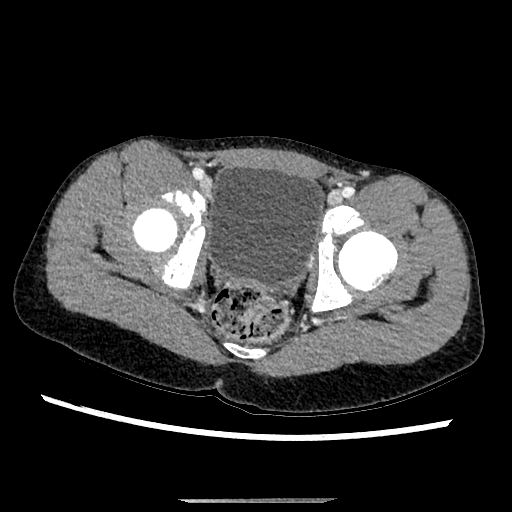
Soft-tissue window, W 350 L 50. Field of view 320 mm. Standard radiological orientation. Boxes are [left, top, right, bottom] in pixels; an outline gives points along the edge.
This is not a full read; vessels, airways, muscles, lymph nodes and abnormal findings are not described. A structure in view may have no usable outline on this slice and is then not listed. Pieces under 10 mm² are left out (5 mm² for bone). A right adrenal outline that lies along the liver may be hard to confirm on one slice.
Axial CT image, 10 y, boy, contrast-enhanced.
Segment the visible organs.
[{"structure": "head of the right femur", "location": ["outline 151,208 166,210 173,216 177,225 175,240 168,248 161,252 151,252 143,249 138,244 134,236 134,224 136,219 144,211"]},
{"structure": "bladder", "location": ["outline 226,165 280,169 307,176 320,186 323,208 315,246 304,272 295,282 272,288 235,281 224,277 212,264 207,250 208,220 215,177 218,170"]},
{"structure": "rectum", "location": ["outline 229,282 264,288 285,297 292,309 287,332 276,342 264,346 237,343 215,333 209,321 210,303 217,291"]},
{"structure": "head of the left femur", "location": ["outline 363,231 373,231 384,236 391,242 397,253 396,264 391,273 379,285 369,291 362,291 349,284 342,276 338,266 338,255 344,243 353,235"]},
{"structure": "remaining bones", "location": ["outline 177,191 186,194 192,203 195,201 192,195 194,191 204,199 204,209 200,209 199,212 201,219 200,225 203,227 205,233 192,277 189,284 184,288 171,286 165,283 162,278 164,267 178,252 180,244 194,221 193,215 191,213 186,215 176,203 175,196", "[164, 194, 171, 200]", "outline 226,343 236,344 246,349 260,349 263,350 265,353 255,358 241,357 229,350 224,345", "outline 341,205 354,209 358,214 357,216 363,221 361,225 344,233 331,231 331,242 334,246 333,269 341,284 351,296 351,301 337,308 314,311 312,306 317,289 319,270 318,245 324,240 326,235 322,230 323,219 329,210"]},
{"structure": "body surface (skin)", "location": ["outline 140,136 287,138 418,178 457,209 469,231 477,265 484,326 479,355 471,365 454,375 397,399 342,411 281,413 235,403 211,391 183,391 149,383 91,361 36,334 20,319 13,292 22,260 48,205 62,183 84,160"]}]